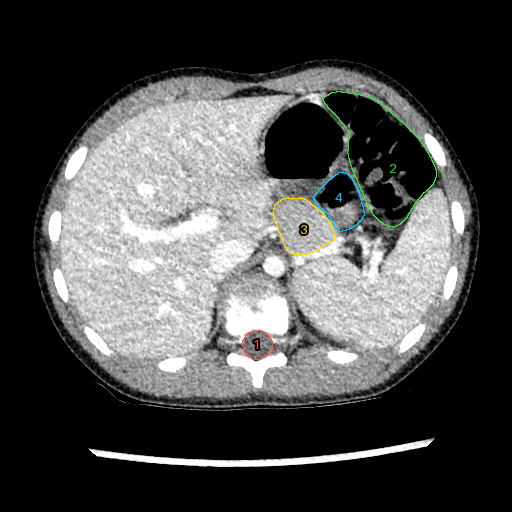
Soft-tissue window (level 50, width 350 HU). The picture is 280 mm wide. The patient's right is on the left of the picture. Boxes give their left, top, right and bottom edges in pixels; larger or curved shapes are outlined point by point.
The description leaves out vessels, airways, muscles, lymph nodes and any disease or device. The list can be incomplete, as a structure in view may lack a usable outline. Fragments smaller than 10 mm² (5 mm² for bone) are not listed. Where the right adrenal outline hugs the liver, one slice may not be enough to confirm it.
Transverse CT slice, 9-year-old boy, with intravenous contrast.
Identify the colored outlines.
1: spinal canal
2: large intestine
3: pancreas
4: small intestine
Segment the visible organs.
- Spinal canal: left=242, top=330, right=272, bottom=359
- Liver: outline (280, 95) (289, 97) (265, 121) (256, 142) (257, 166) (270, 191) (267, 224) (255, 249) (220, 278) (205, 339) (189, 353) (164, 359) (139, 358) (118, 350) (82, 317) (70, 295) (62, 267) (64, 205) (82, 165) (112, 129) (148, 107) (170, 102)
- Spleen: outline (434, 187) (441, 189) (447, 199) (449, 261) (439, 294) (418, 322) (399, 341) (378, 350) (342, 345) (313, 327) (292, 293) (291, 277) (295, 269) (319, 257) (335, 255) (350, 262) (366, 276) (377, 276) (398, 243) (416, 204)
- Stomach: outline (308, 99) (321, 104) (338, 121) (346, 134) (345, 148) (335, 169) (314, 191) (307, 195) (282, 195) (270, 185) (260, 168) (259, 142) (278, 112) (293, 102)
- Pancreas: outline (283, 198) (304, 198) (320, 210) (333, 228) (335, 234) (333, 240) (307, 254) (290, 253) (281, 239) (273, 218) (274, 205)
- Small intestine: left=313, top=172, right=364, bottom=231
- Large intestine: outline (336, 91) (366, 95) (379, 101) (418, 137) (435, 166) (433, 184) (396, 226) (380, 222) (366, 203) (348, 158) (348, 131) (322, 99)
- Bones: left=48, top=212, right=61, bottom=240; left=54, top=270, right=67, bottom=300; outline (81, 148) (84, 148) (86, 150) (85, 158) (76, 173) (69, 178) (66, 176) (66, 166) (72, 155); left=85, top=328, right=110, bottom=354; left=159, top=358, right=185, bottom=371; left=226, top=295, right=287, bottom=337; outline (231, 354) (245, 356) (254, 361) (260, 360) (268, 356) (282, 354) (285, 357) (286, 361) (281, 366) (274, 366) (268, 368) (263, 374) (261, 385) (257, 387) (253, 384) (251, 375) (246, 369) (241, 366) (231, 365) (228, 362) (228, 357); left=328, top=350, right=355, bottom=363; outline (420, 324) (424, 327) (422, 334) (414, 344) (406, 350) (402, 351) (400, 349) (400, 343) (402, 340) (416, 326); outline (426, 135) (430, 135) (433, 137) (441, 147) (445, 159) (445, 162) (443, 164) (438, 163) (432, 156) (426, 145); left=444, top=267, right=457, bottom=297; left=452, top=202, right=463, bottom=232
- Skin surface: outline (312, 60) (358, 62) (393, 78) (432, 116) (463, 166) (475, 194) (479, 237) (470, 288) (456, 322) (433, 352) (406, 378) (388, 391) (362, 401) (295, 408) (206, 410) (149, 405) (118, 393) (97, 378) (63, 341) (47, 311) (36, 276) (33, 252) (36, 215) (44, 189) (64, 150) (104, 101) (146, 76) (186, 67) (266, 72)